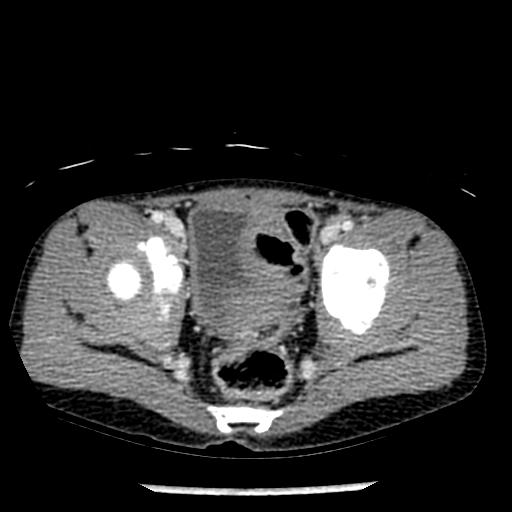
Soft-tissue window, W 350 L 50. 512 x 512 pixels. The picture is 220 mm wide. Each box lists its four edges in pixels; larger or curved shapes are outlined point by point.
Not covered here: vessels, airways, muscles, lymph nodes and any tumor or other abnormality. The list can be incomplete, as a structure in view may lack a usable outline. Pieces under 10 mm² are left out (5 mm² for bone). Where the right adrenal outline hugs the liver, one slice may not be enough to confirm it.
Pediatric CT, axial slice, male, 5 years old, with intravenous and oral contrast.
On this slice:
| Organ or tissue | Where |
|---|---|
| Right femoral head | left=109, top=264, right=139, bottom=297 |
| Urinary bladder | outline (202, 204) (267, 204) (285, 209) (280, 224) (262, 225) (252, 238) (253, 254) (262, 262) (282, 270) (290, 287) (284, 307) (270, 322) (225, 337) (197, 318) (192, 298) (188, 218) (190, 210) |
| Rectum | outline (268, 343) (277, 345) (291, 362) (293, 374) (286, 390) (280, 396) (268, 400) (243, 400) (224, 394) (212, 375) (215, 357) (230, 347) |
| Large intestine | outline (306, 207) (314, 211) (318, 227) (308, 249) (308, 273) (297, 317) (277, 341) (251, 340) (232, 343) (233, 338) (239, 334) (257, 330) (257, 335) (262, 337) (278, 326) (280, 315) (293, 294) (292, 279) (285, 267) (268, 262) (256, 251) (255, 240) (260, 231) (283, 226) (285, 216) (291, 209) |
| Other bones | outline (150, 236) (159, 237) (160, 241) (166, 248) (165, 254) (167, 256) (172, 255) (177, 260) (176, 265) (180, 268) (182, 276) (175, 292) (170, 291) (166, 287) (163, 288) (160, 292) (156, 292) (156, 288) (152, 282) (153, 272) (149, 258) (146, 252) (138, 247) (141, 242) (145, 244); outline (211, 406) (217, 408) (247, 407) (272, 412) (280, 410) (281, 413) (274, 417) (269, 427) (262, 432) (256, 431) (255, 428) (259, 425) (259, 423) (256, 421) (229, 421) (227, 425) (230, 428) (230, 430) (228, 432) (223, 432) (217, 426) (216, 417) (208, 409); outline (339, 245) (360, 250) (375, 249) (387, 262) (385, 284) (381, 298) (377, 302) (377, 315) (362, 333) (344, 327) (340, 319) (326, 309) (323, 302) (321, 284) (323, 264) (334, 253) (332, 249) |
| Outer skin contour | outline (218, 178) (265, 178) (324, 186) (402, 204) (436, 223) (463, 256) (479, 303) (486, 354) (483, 369) (473, 388) (443, 409) (382, 431) (317, 448) (277, 452) (259, 452) (228, 445) (208, 448) (170, 445) (79, 419) (50, 404) (26, 368) (12, 330) (12, 307) (20, 276) (39, 236) (59, 216) (95, 198) |